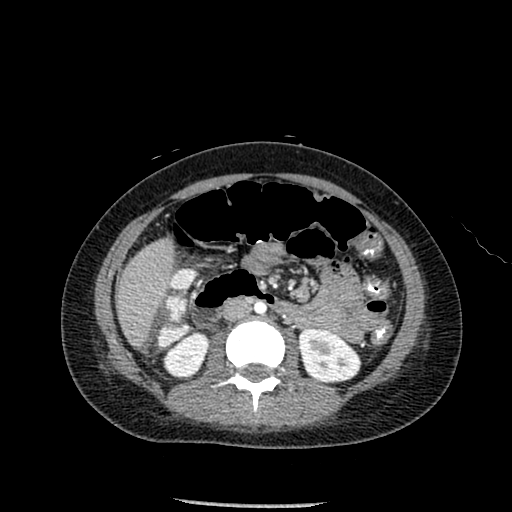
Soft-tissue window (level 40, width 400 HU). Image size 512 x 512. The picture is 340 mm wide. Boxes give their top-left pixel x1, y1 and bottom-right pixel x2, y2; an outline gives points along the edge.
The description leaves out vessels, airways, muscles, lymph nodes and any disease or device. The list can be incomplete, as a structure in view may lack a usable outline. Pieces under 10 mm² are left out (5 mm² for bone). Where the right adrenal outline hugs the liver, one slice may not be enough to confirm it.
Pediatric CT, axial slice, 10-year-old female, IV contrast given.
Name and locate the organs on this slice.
- Liver: outline [164, 238, 170, 238, 173, 243, 171, 272, 144, 344, 141, 348, 137, 348, 129, 342, 120, 325, 117, 311, 118, 285, 128, 264, 148, 245]
- Large intestine: outline [183, 267, 191, 268, 197, 274, 186, 297, 186, 322, 189, 331, 169, 347, 158, 349, 158, 331, 162, 319, 163, 304, 170, 288, 170, 281, 173, 275]; outline [243, 179, 300, 184, 320, 194, 347, 200, 381, 234, 383, 255, 371, 261, 351, 251, 340, 252, 328, 233, 316, 225, 306, 227, 283, 241, 264, 241, 250, 246, 221, 242, 190, 247, 179, 245, 171, 228, 174, 210, 196, 194]; x1=362 y1=274 x2=391 y2=299; x1=370 y1=318 x2=393 y2=347
- Right kidney: x1=164 y1=333 x2=208 y2=377
- Duodenum: outline [235, 268, 251, 271, 264, 292, 287, 302, 293, 308, 292, 311, 289, 313, 281, 312, 255, 297, 237, 296, 229, 298, 224, 303, 221, 316, 213, 326, 197, 326, 192, 320, 190, 312, 192, 298, 209, 278, 220, 272]
- Spinal canal: x1=241 y1=363 x2=268 y2=381
- Small intestine: outline [310, 228, 319, 228, 329, 237, 336, 254, 345, 258, 354, 269, 368, 298, 387, 303, 387, 314, 375, 322, 359, 343, 352, 343, 330, 329, 299, 327, 293, 323, 291, 318, 296, 307, 309, 301, 320, 286, 316, 265, 285, 259, 257, 275, 241, 264, 244, 255, 254, 246, 283, 244]
- Left kidney: x1=299 y1=329 x2=359 y2=381
- Bones: x1=226 y1=320 x2=284 y2=367; outline [237, 374, 254, 383, 260, 382, 270, 377, 275, 378, 278, 380, 278, 382, 271, 390, 263, 391, 259, 395, 258, 404, 255, 409, 253, 406, 251, 392, 246, 389, 239, 389, 234, 383, 230, 381, 230, 379]
- Skin surface: outline [260, 140, 302, 144, 349, 160, 383, 181, 420, 219, 449, 266, 461, 306, 461, 348, 451, 381, 439, 400, 409, 425, 382, 437, 349, 445, 256, 449, 215, 443, 156, 443, 135, 437, 113, 425, 88, 403, 66, 364, 60, 310, 72, 262, 102, 215, 126, 191, 151, 173, 202, 150]